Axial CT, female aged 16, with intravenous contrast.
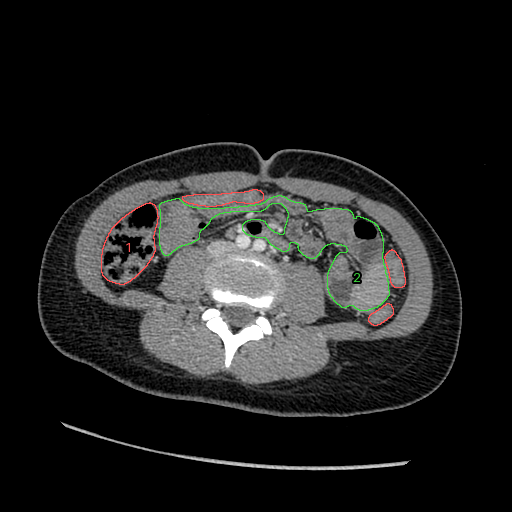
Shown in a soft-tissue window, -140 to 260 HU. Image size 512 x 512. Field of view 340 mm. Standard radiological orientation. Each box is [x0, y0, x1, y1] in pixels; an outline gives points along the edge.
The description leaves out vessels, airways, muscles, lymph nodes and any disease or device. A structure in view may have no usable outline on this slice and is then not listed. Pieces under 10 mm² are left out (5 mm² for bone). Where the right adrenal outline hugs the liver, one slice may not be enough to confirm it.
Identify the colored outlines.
1: large intestine
2: small intestine
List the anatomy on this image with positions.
| Organ or tissue | Where |
|---|---|
| Small intestine | outline 277,195 305,204 308,211 348,209 354,218 360,216 374,222 383,240 382,258 389,290 387,298 368,310 359,310 352,305 341,307 333,300 327,288 327,273 335,256 347,250 343,245 328,244 316,257 309,258 298,250 294,242 289,244 288,250 281,251 264,237 251,236 242,230 245,221 260,219 282,234 288,213 280,203 272,203 261,211 220,213 200,231 197,240 178,247 168,255 160,249 161,202 179,198 193,207 223,208 260,204 |
| Large intestine | outline 149,202 155,205 158,216 153,236 155,246 153,256 130,281 119,284 107,280 101,272 101,254 108,233 122,217; [182, 189, 263, 206]; [368, 303, 393, 325]; [384, 249, 405, 287] |
| Bones | outline 210,308 216,309 220,313 220,317 225,322 232,334 239,333 245,327 254,324 260,316 269,322 271,333 265,333 263,337 258,340 248,340 240,345 234,352 231,362 227,367 225,365 225,347 222,339 206,325 207,320 202,318 203,313; outline 215,288 219,290 220,289 223,292 228,290 232,294 241,294 251,298 265,295 272,295 273,298 269,306 263,308 251,306 245,302 226,303 218,301 213,297 212,291; outline 235,258 257,260 266,267 261,265 257,266 251,261 242,261 240,259 |
| Skin surface | outline 210,142 237,142 266,156 290,149 341,156 379,174 412,202 444,245 455,269 461,296 461,328 455,359 436,389 410,405 377,413 349,417 275,417 149,395 66,356 51,343 38,313 38,280 46,244 63,213 77,199 132,164 |